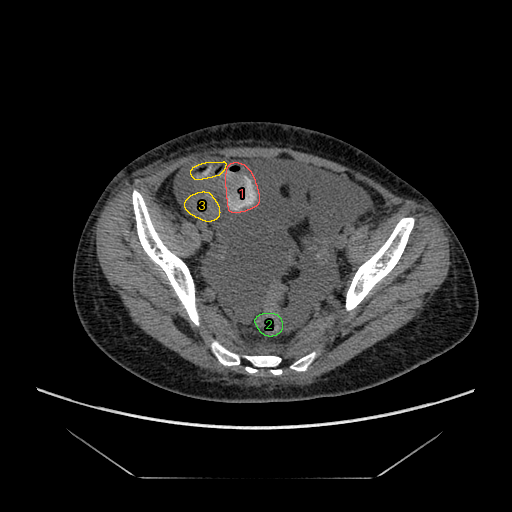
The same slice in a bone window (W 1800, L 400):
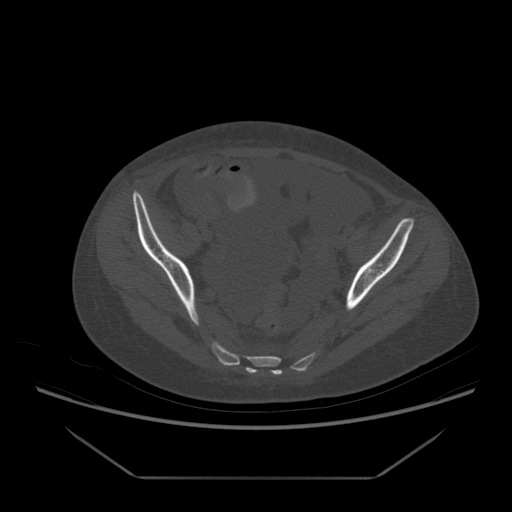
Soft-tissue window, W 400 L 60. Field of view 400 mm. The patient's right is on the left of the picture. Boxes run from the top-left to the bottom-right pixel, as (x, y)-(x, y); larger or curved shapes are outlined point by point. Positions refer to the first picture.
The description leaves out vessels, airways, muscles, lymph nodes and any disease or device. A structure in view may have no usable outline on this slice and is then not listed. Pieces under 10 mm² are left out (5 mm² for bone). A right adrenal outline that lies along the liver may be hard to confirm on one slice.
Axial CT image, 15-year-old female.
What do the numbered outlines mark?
1: small bowel
2: rectum
3: large bowel
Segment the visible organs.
| Label | Position |
|---|---|
| Small bowel | (225, 162)-(259, 212) |
| Large bowel | (184, 191)-(220, 221); (190, 161)-(226, 179) |
| Rectum | (254, 313)-(282, 336) |
| Bone | outline (134, 192) (137, 192) (142, 197) (152, 225) (162, 243) (186, 265) (189, 271) (194, 288) (195, 310) (198, 320) (196, 324) (190, 318) (165, 272) (142, 247) (137, 233) (132, 200); outline (215, 342) (227, 351) (234, 354) (238, 358) (239, 362) (236, 365) (223, 364) (219, 360) (212, 347) (212, 345); (247, 368)-(255, 373); (248, 356)-(280, 365); (272, 369)-(281, 374); outline (312, 353) (314, 355) (305, 369) (300, 371) (293, 368) (293, 366) (300, 359); outline (403, 218) (411, 218) (413, 220) (413, 226) (398, 261) (355, 307) (348, 309) (346, 306) (346, 295) (357, 270) (380, 249) |
| Body surface (skin) | outline (251, 121) (298, 126) (342, 140) (404, 180) (436, 208) (467, 257) (477, 291) (477, 315) (461, 341) (411, 371) (375, 387) (335, 397) (283, 403) (220, 403) (179, 395) (128, 371) (93, 342) (76, 310) (72, 277) (82, 232) (106, 187) (128, 164) (165, 142) (210, 126) |